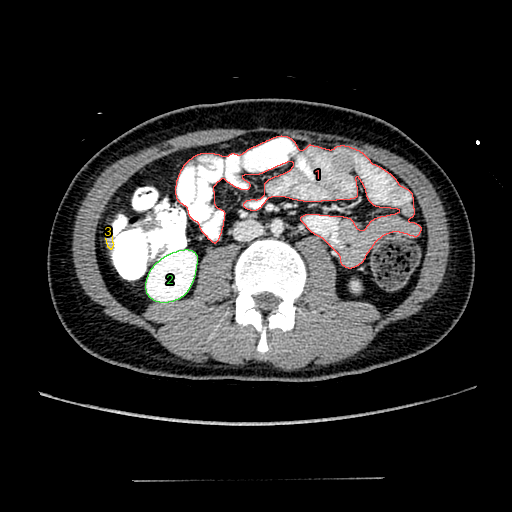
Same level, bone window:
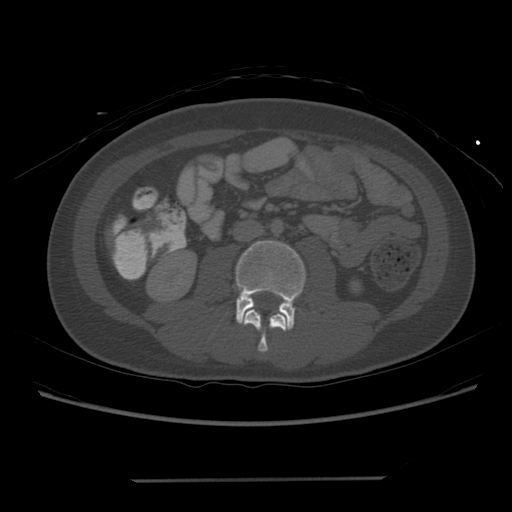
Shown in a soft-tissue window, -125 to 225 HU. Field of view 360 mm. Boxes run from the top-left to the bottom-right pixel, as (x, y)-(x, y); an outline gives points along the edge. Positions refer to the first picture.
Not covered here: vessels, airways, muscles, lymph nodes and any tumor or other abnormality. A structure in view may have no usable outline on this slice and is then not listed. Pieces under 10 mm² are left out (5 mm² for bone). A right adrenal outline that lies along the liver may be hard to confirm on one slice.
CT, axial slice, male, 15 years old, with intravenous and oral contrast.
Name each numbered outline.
1: small intestine
2: right kidney
3: liver
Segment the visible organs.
Liver: (105, 226)-(113, 249)
Small intestine: outline (281, 135) (291, 138) (300, 150) (309, 144) (330, 150) (344, 145) (362, 152) (412, 193) (414, 214) (408, 220) (421, 227) (419, 234) (415, 237) (398, 231) (387, 233) (374, 243) (361, 263) (345, 267) (339, 255) (311, 232) (300, 217) (305, 214) (343, 216) (363, 230) (374, 218) (399, 210) (373, 205) (357, 176) (357, 196) (354, 198) (303, 201) (272, 196) (256, 210) (245, 208) (243, 203) (246, 200) (256, 200) (264, 194) (264, 183) (268, 179) (291, 168) (293, 163) (288, 161) (259, 174) (243, 175) (250, 184) (248, 189) (235, 187) (223, 178) (216, 183) (213, 187) (214, 203) (225, 213) (219, 238) (212, 242) (176, 198) (176, 180) (183, 165) (200, 153) (239, 155); 72.2 cm²
Large intestine: outline (141, 184) (155, 186) (160, 197) (171, 193) (183, 207) (187, 215) (185, 246) (163, 253) (148, 265) (142, 278) (132, 281) (124, 279) (112, 261) (111, 254) (115, 243) (112, 219) (115, 213) (128, 215) (131, 212) (132, 195); (370, 234)-(421, 292); 35.4 cm²
Right kidney: (145, 249)-(197, 302); 10.4 cm²
Left kidney: (348, 278)-(361, 293)
Bones: outline (264, 239) (286, 244) (295, 251) (303, 263) (305, 280) (302, 291) (292, 302) (295, 311) (293, 326) (290, 329) (270, 326) (269, 318) (278, 310) (283, 300) (268, 290) (251, 295) (254, 309) (261, 319) (258, 329) (236, 320) (236, 300) (240, 294) (236, 286) (236, 265) (241, 255) (252, 244); (258, 334)-(267, 351)
Skin surface: outline (247, 98) (306, 100) (370, 114) (406, 134) (447, 175) (467, 214) (475, 271) (463, 313) (451, 330) (431, 348) (392, 365) (324, 381) (192, 380) (148, 375) (106, 363) (83, 350) (67, 332) (50, 295) (48, 244) (60, 202) (78, 171) (104, 146) (155, 116) (186, 106)